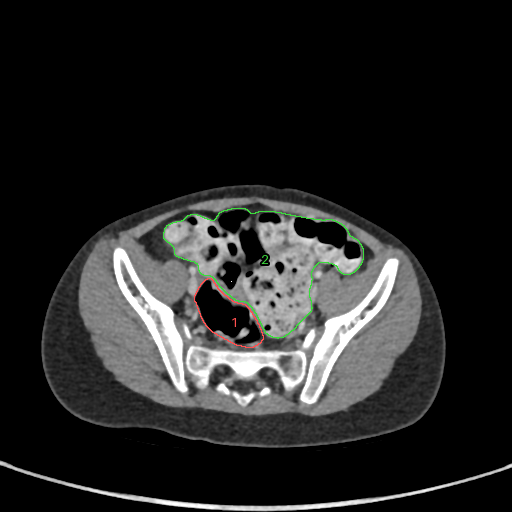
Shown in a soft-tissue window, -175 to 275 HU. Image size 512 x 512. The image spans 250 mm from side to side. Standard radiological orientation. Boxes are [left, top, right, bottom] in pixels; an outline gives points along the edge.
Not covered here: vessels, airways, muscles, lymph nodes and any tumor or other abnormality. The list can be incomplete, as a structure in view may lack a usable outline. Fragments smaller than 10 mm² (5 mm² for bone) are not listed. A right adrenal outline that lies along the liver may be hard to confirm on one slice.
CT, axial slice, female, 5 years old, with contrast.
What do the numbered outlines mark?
1: rectum
2: large bowel
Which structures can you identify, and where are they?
Large bowel: outline 231,208 245,208 251,213 275,211 335,220 361,244 362,262 350,274 341,273 331,263 319,262 311,272 311,311 288,334 272,337 265,333 246,302 232,298 211,276 201,274 193,261 176,256 173,247 163,238 166,225 187,215 197,214 213,220 219,212
Rectum: outline 207,278 211,278 217,287 230,299 245,304 250,309 263,335 260,343 253,347 236,345 212,332 205,325 194,301 194,295 200,284
Bone: outline 118,248 126,253 147,291 171,310 184,359 190,345 198,342 219,352 302,349 308,365 326,322 357,306 372,289 388,260 395,259 397,268 384,304 351,337 314,401 307,403 301,398 305,379 287,387 276,368 269,365 243,376 227,363 216,363 209,368 207,380 202,385 184,368 185,389 180,390 147,326 120,289 114,271 114,252; [219, 384, 227, 393]; [230, 391, 255, 408]; [304, 332, 314, 346]
Body surface (skin): outline 240,184 294,188 320,196 387,230 414,254 433,286 445,331 441,382 431,405 420,418 396,431 345,443 310,447 241,447 193,441 154,430 96,425 72,414 56,398 42,364 42,329 52,294 83,244 104,226 138,210 192,192